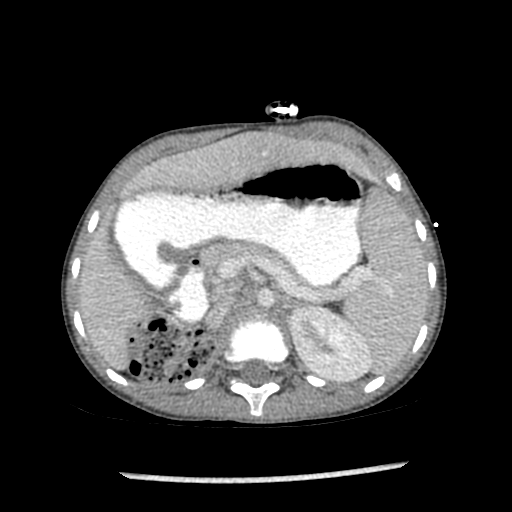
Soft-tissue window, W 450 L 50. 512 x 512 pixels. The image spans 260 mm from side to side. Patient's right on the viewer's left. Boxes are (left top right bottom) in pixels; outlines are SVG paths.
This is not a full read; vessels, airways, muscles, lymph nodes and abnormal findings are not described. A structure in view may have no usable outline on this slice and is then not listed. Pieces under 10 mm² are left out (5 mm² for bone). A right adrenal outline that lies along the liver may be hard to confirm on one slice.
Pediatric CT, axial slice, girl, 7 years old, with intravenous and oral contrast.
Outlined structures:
Spinal canal: (241 359 271 385). The liver is at outline M114 201L117 205L109 229V249L122 270L149 292L147 311L139 319L130 322L123 332L126 363L123 369L110 365L94 345L84 320L80 299L84 258Z; outline M250 129L275 132L299 140L342 144L379 183L361 177L336 161H302L270 165L212 189L151 184L124 198L119 196L130 178L152 162Z; 34.5 cm². The gallbladder is at (152 296 164 307). Spleen: outline M371 185L383 188L403 211L421 252L426 284V304L418 333L400 361L382 374L373 371L372 348L344 311L346 299L374 280L362 233V215Z; 24.3 cm². Stomach: outline M320 162L343 166L360 179L364 188L358 216L363 254L333 285L309 286L282 255L269 247L251 241L222 240L184 252L165 247L163 251L179 264V271L164 290L156 291L134 277L112 250L110 235L117 207L122 200L138 191L159 186L209 192L274 166Z; 54.5 cm². Pancreas: outline M226 242L253 244L270 251L290 267L300 281L285 268L265 256L251 252H237L219 260L214 267V271L220 279L225 281L236 279L240 281L241 285L236 292L224 295L214 301L209 296L206 288V270L200 259V254L211 246Z; 4.7 cm². Duodenum: (165 257 210 322); 5.0 cm². Large intestine at outline M150 312L166 313L184 324L204 326L214 334L220 346L210 369L188 381L170 385H151L136 380L128 369L124 335L130 324L138 322Z; 14.0 cm². Left kidney at outline M303 306L329 309L348 320L357 329L371 352L370 366L363 376L352 381H333L315 375L304 365L293 344L288 325L290 314Z; 12.1 cm². Bones at (71 258 80 277); (74 311 85 336); (88 211 98 232); (106 369 127 385); (185 378 204 389); (226 321 287 361); outline M232 380L245 383L253 388H258L266 383L273 382L277 384L279 388L271 393L265 399L261 407V414L254 415L250 412L251 407L249 402L241 394L231 389Z; (307 375 325 386); (364 376 384 392); (386 173 400 190); (412 325 427 352); (415 219 426 240); (427 262 435 287). Skin surface at outline M282 105L307 114L334 116L352 122L372 136L407 176L433 222L445 268V309L435 343L420 368L400 389L376 405L347 415L255 425L181 421L142 411L115 396L95 379L77 355L68 335L62 311V270L78 221L111 169L144 140L178 128L258 120Z.